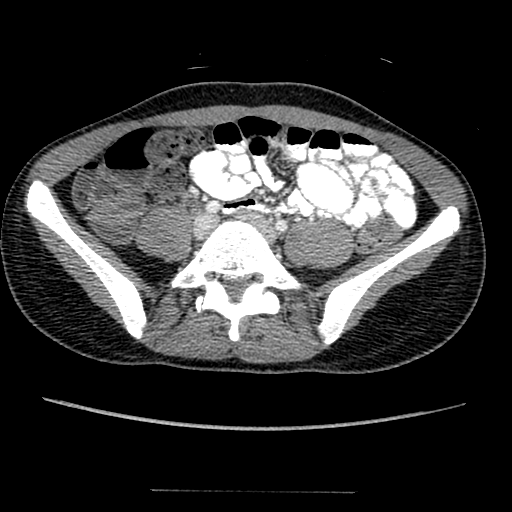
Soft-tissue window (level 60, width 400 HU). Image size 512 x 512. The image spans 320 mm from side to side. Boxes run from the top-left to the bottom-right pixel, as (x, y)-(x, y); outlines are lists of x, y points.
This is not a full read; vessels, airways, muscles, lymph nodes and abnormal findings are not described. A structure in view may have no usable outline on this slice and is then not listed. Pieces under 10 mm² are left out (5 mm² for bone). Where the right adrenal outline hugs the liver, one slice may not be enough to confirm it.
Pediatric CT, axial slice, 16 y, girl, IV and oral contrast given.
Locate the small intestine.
Outline (247, 114) (307, 128) (346, 130) (366, 137) (388, 152) (410, 177) (416, 204) (413, 224) (404, 227) (384, 211) (360, 227) (321, 213) (305, 216) (250, 208) (233, 214) (224, 213) (221, 203) (191, 179) (189, 163) (207, 145) (209, 130) (213, 126).
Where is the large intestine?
Outline (147, 125) (198, 127) (207, 133) (207, 143) (195, 154) (184, 154) (179, 158) (187, 171) (185, 188) (175, 197) (164, 200) (146, 193) (146, 207) (133, 239) (124, 245) (109, 245) (91, 229) (75, 206) (72, 200) (74, 178) (87, 160) (117, 137) (130, 129); outline (383, 213) (387, 214) (400, 227) (403, 237) (380, 251) (370, 254) (358, 253) (355, 249) (355, 242) (360, 230) (375, 217).
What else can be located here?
- Skeleton: outline (36, 181) (41, 182) (48, 189) (72, 231) (134, 285) (145, 315) (145, 322) (139, 337) (128, 331) (110, 293) (85, 260) (63, 238) (29, 211) (28, 191); outline (226, 224) (245, 224) (260, 233) (271, 252) (298, 284) (289, 289) (268, 285) (264, 290) (276, 296) (278, 310) (242, 317) (236, 340) (229, 336) (231, 324) (224, 315) (211, 308) (197, 309) (197, 298) (206, 292) (203, 285) (181, 287) (172, 284) (206, 240) with a hole (208, 271) (231, 277) (259, 272) (263, 280) (249, 286) (241, 300) (233, 304) (218, 282) (205, 278); outline (450, 206) (454, 207) (459, 215) (457, 229) (447, 237) (402, 260) (376, 279) (354, 306) (338, 336) (327, 343) (319, 326) (332, 290) (401, 251) (415, 241) (440, 213)
- Outer skin contour: outline (216, 80) (299, 82) (333, 90) (422, 140) (461, 172) (473, 192) (481, 219) (485, 271) (471, 313) (451, 338) (411, 363) (374, 373) (212, 372) (95, 361) (58, 345) (23, 315) (1, 273) (0, 239) (1, 213) (10, 189) (26, 163) (54, 140) (155, 94) (184, 84)